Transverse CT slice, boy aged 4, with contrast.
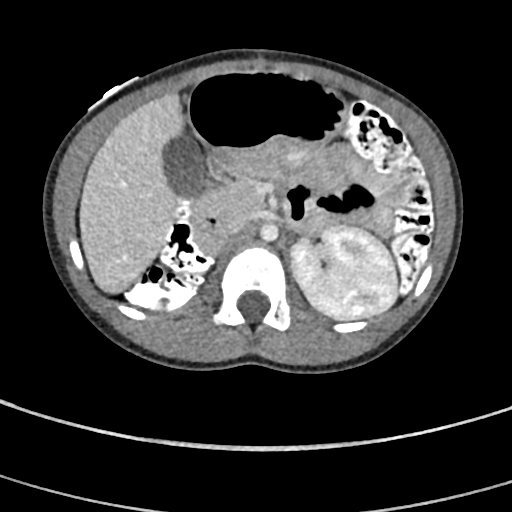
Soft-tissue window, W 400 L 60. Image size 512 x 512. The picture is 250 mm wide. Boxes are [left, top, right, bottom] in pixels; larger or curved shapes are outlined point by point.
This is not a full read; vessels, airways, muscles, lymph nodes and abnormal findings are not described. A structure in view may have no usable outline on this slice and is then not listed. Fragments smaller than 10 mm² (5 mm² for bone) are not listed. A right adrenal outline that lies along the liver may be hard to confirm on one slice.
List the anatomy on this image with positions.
| Organ or tissue | Where |
|---|---|
| Liver | outline 171,94 176,95 179,101 180,130 162,145 159,159 175,208 173,215 159,249 144,269 122,290 106,293 97,285 89,268 80,230 79,212 86,177 99,150 126,116 |
| Large bowel | outline 177,197 189,200 191,237 197,247 215,261 192,298 172,311 161,312 132,303 123,292 158,254 176,212; outline 359,98 379,107 401,127 421,162 429,184 433,209 431,245 413,285 404,296 399,294 400,271 390,246 395,209 404,182 391,174 375,171 341,134 348,119 349,104 |
| Gallbladder | outline 179,134 185,134 195,141 200,151 204,171 204,180 201,188 188,196 180,195 169,187 162,164 162,151 164,146 173,137 |
| Stomach | outline 258,70 296,74 337,90 347,103 347,116 341,129 316,143 276,137 252,150 204,146 187,119 187,101 192,86 215,73 |
| Duodenum | outline 206,190 210,190 214,194 215,212 227,235 227,241 213,256 205,253 193,238 191,212 200,195 |
| Small bowel | outline 277,139 303,146 345,141 360,160 368,163 374,174 399,180 401,187 393,205 390,235 383,238 351,222 334,223 315,236 304,235 284,222 278,193 268,181 241,177 224,183 208,169 206,159 212,151 255,152 |
| Pancreas | outline 240,180 248,181 260,192 266,203 266,208 264,210 251,210 242,213 234,216 227,222 224,222 219,218 217,213 215,203 216,193 220,188 229,186 |
| Vertebral canal | outline 250,290 257,290 261,292 268,298 270,302 270,309 267,314 257,321 248,320 238,310 239,298 245,292 |
| Left kidney | outline 339,224 356,226 371,233 386,247 393,260 397,298 377,315 355,320 328,317 308,301 293,275 290,248 295,244 316,245 327,229 |
| Bone | [70, 241, 82, 268]; [119, 305, 145, 319]; outline 255,247 263,248 273,254 279,260 283,270 285,300 289,307 289,325 283,330 264,322 271,303 268,296 259,289 247,289 237,298 236,307 244,320 242,323 230,325 223,322 217,323 214,320 214,316 220,311 223,303 222,281 226,268 235,256; [334, 322, 365, 332]; [415, 266, 431, 295] |
| Body surface (skin) | outline 233,48 303,53 357,70 400,93 425,112 437,125 451,150 463,201 461,237 453,268 437,299 419,323 397,344 367,363 342,371 310,374 253,365 206,371 160,365 134,355 101,333 72,300 54,269 44,234 43,192 52,159 70,129 100,97 127,80 192,56 |